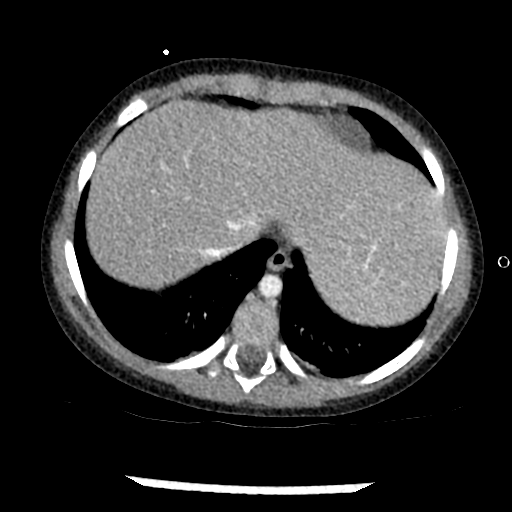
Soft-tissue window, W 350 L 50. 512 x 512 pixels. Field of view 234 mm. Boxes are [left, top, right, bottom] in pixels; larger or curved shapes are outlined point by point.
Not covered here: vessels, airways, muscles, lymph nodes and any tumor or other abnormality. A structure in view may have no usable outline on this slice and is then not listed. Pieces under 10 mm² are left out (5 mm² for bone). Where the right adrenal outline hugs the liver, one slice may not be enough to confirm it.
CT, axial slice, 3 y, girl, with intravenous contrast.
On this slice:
Right lung at outline 81,214 85,249 93,265 112,282 162,304 251,244 268,240 275,247 265,259 261,276 235,306 223,330 208,345 191,347 186,353 164,361 141,355 127,347 106,326 92,304 76,256 77,221 with a hole 188,310 196,323 195,331 190,322 183,324. Left lung: outline 297,256 303,263 305,275 317,299 344,324 370,332 392,332 419,319 422,327 398,353 372,369 348,375 326,374 308,355 301,357 291,349 282,334 280,317 284,277 295,267 with a hole 325,337 334,349 333,354 321,347; outline 355,108 360,108 362,110 372,112 390,126 392,126 417,153 424,164 425,170 422,170 411,161 395,155 381,145 372,136 366,126 352,113 352,110. Esophagus at [266, 248, 289, 272]. Liver at outline 177,98 196,99 236,110 275,106 316,114 330,134 348,148 380,150 418,169 436,190 446,218 440,279 423,310 411,320 392,326 366,326 345,319 319,295 302,250 276,231 261,235 160,290 134,287 104,273 93,260 85,237 86,203 96,163 121,131 150,110. Bones: outline 67,241 70,242 75,255 79,275 83,286 85,298 84,302 74,285 67,266 65,258 65,245; [78, 152, 95, 189]; [118, 99, 146, 124]; outline 220,338 223,338 223,347 207,363 192,368 171,369 167,367 189,359 203,352 212,346; [224, 344, 238, 370]; outline 268,353 271,354 273,359 275,368 274,371 265,374 264,377 258,383 246,392 235,376 238,375 248,380 263,376 264,374 261,372 261,369 266,362; [280, 346, 303, 375]; outline 418,340 423,341 421,346 413,356 401,367 376,381 369,383 361,382 368,375 401,354; [423, 150, 444, 194]; outline 451,229 455,232 458,249 456,255 456,262 451,279 443,292 443,261 445,256 447,235. The skin surface is at outline 212,57 253,59 326,70 381,86 421,114 453,158 469,193 481,235 481,288 469,318 444,355 423,376 392,397 359,411 331,417 270,419 195,409 141,391 108,374 72,343 56,319 43,284 40,250 50,197 70,151 100,111 138,78 174,62.